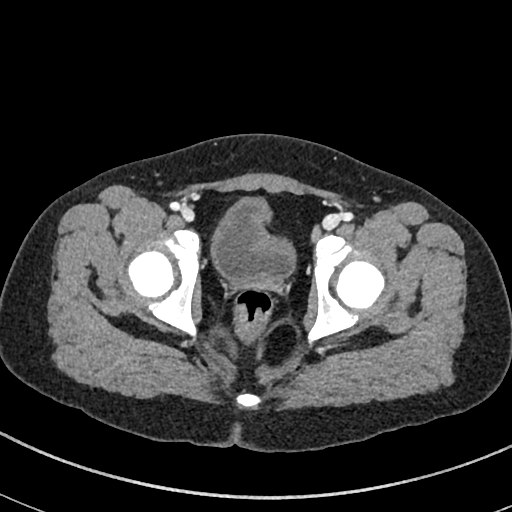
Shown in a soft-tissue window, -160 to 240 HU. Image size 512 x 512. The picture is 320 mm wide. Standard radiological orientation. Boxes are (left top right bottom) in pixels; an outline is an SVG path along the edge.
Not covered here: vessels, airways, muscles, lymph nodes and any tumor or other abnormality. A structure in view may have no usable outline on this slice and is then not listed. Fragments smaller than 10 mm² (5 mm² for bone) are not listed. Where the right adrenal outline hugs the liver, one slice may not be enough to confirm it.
Pediatric CT, axial slice, 10-year-old female, contrast given.
Outlined structures:
The urinary bladder is at outline M244 196L265 198L273 216L271 220L263 222V227L269 234L283 236L293 244L295 267L290 276L249 282L231 281L214 267L210 257L213 231L223 215Z. Rectum: (232 289 273 347). The right proximal femur is at (128 251 172 296). Left proximal femur: (336 261 384 308). Other bones at outline M178 230L193 232L198 237V249L196 252L198 269L190 304L191 318L195 328L194 334L158 318L149 308L150 304L160 303L181 285L182 275L178 264L179 260L165 243L171 239L177 244L178 241L174 233Z; (237 394 259 405); outline M329 235L342 238L345 242L344 245H348L351 250L333 267L334 269L327 284L328 293L349 314L352 316L356 315L357 319L349 327L310 340L308 336L315 323L318 307L314 271L318 259L316 245L319 240Z. Skin surface: outline M236 134H277L333 148L423 188L461 215L480 234L497 263L510 293L511 305L510 371L486 399L456 415L358 443L307 453L263 454L236 447L149 441L47 397L1 364V283L26 234L55 200L112 168Z.